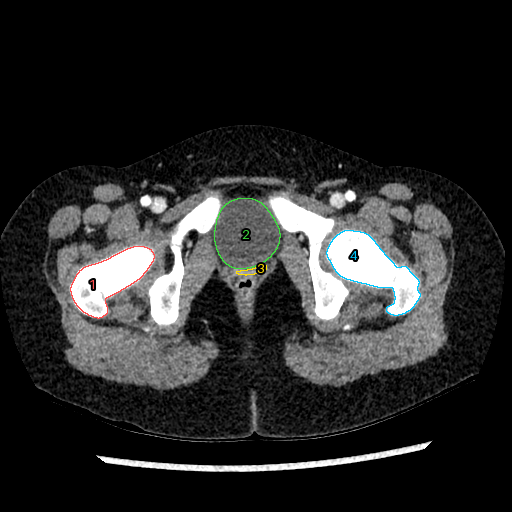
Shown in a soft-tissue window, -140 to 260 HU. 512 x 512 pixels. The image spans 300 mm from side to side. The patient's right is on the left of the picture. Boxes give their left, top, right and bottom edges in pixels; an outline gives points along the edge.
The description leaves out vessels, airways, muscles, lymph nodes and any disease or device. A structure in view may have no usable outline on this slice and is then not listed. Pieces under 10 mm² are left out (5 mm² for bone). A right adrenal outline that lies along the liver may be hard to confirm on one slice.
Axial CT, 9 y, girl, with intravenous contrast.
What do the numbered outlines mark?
1: right proximal femur
2: urinary bladder
3: uterus and cervix
4: left proximal femur
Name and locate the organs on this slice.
- Right proximal femur: outline (133, 246) (144, 246) (153, 252) (154, 258) (147, 270) (139, 279) (105, 299) (107, 313) (102, 317) (93, 317) (83, 312) (74, 302) (70, 291) (71, 284) (79, 270)
- Urinary bladder: outline (237, 198) (252, 198) (261, 202) (274, 218) (280, 233) (279, 243) (271, 256) (247, 268) (234, 268) (226, 264) (218, 254) (214, 241) (216, 219) (221, 208)
- Rectum: outline (247, 276) (251, 276) (255, 282) (249, 296) (245, 301) (243, 301) (236, 290) (236, 282) (239, 279)
- Uterus and cervix: left=236, top=265, right=266, bottom=275
- Left proximal femur: outline (344, 230) (368, 234) (397, 267) (406, 266) (418, 279) (417, 289) (420, 296) (410, 310) (398, 315) (388, 313) (386, 307) (392, 304) (395, 298) (391, 287) (377, 287) (353, 281) (340, 276) (335, 271) (326, 251) (332, 239)
- Other bones: outline (209, 197) (214, 197) (219, 201) (219, 209) (211, 227) (204, 233) (195, 228) (189, 229) (182, 237) (179, 246) (184, 274) (180, 286) (178, 316) (172, 323) (159, 324) (151, 315) (149, 289) (157, 278) (168, 274) (173, 269) (175, 255) (171, 247) (171, 241) (178, 225) (194, 208); outline (277, 197) (283, 197) (319, 216) (333, 220) (331, 231) (322, 240) (318, 254) (321, 269) (341, 281) (348, 291) (338, 313) (333, 318) (322, 319) (314, 311) (315, 296) (308, 262) (310, 256) (309, 238) (301, 230) (291, 232) (282, 226) (270, 204) (270, 200)
- Skin surface: outline (243, 124) (297, 132) (382, 166) (405, 166) (433, 172) (459, 186) (478, 204) (501, 243) (503, 275) (489, 344) (479, 367) (470, 377) (412, 409) (346, 433) (312, 439) (248, 437) (236, 441) (186, 441) (151, 435) (61, 401) (36, 384) (22, 358) (1, 298) (1, 229) (19, 205) (39, 184) (63, 170) (82, 165) (124, 166) (202, 132)